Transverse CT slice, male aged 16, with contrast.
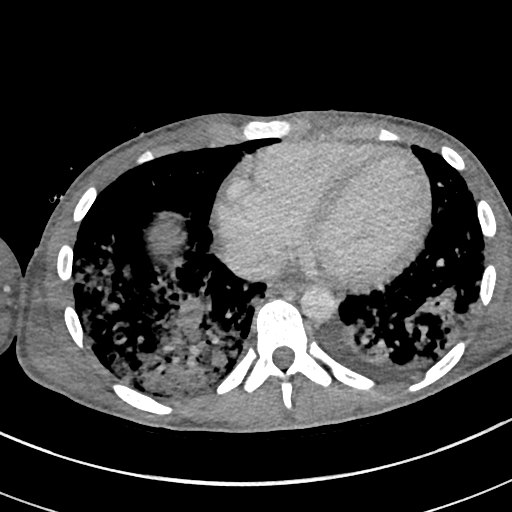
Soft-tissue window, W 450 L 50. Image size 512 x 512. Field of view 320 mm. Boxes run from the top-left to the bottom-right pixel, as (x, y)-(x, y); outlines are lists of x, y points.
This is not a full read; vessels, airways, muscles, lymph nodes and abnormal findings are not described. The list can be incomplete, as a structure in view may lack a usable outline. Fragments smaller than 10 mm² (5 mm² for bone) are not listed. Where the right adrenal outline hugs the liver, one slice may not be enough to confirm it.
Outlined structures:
Spinal canal: (273, 346)-(293, 367)
Right lung: outline (265, 138) (270, 141) (267, 145) (250, 153) (244, 152) (224, 177) (215, 193) (206, 224) (210, 234) (206, 252) (241, 279) (244, 290) (255, 283) (265, 286) (248, 303) (253, 314) (247, 334) (243, 337) (233, 327) (225, 330) (213, 318) (212, 297) (206, 292) (208, 275) (195, 291) (186, 291) (180, 285) (177, 271) (187, 261) (185, 252) (196, 248) (188, 242) (186, 222) (190, 218) (163, 209) (153, 213) (142, 229) (142, 239) (155, 279) (149, 290) (156, 302) (162, 297) (170, 307) (158, 319) (155, 311) (149, 316) (155, 330) (155, 343) (151, 350) (140, 348) (144, 337) (139, 335) (135, 347) (125, 349) (133, 355) (132, 358) (116, 352) (111, 362) (104, 364) (93, 348) (96, 342) (90, 334) (87, 314) (79, 314) (76, 310) (74, 291) (79, 285) (85, 292) (96, 290) (101, 293) (99, 318) (119, 310) (125, 301) (124, 296) (115, 290) (110, 297) (114, 264) (109, 258) (100, 258) (97, 267) (91, 263) (82, 271) (73, 270) (78, 230) (98, 195) (125, 172) (162, 156) with a hole (119, 320) (127, 325) (113, 331) (112, 326) with a hole (123, 335) (127, 337) (126, 341) (116, 345) (113, 339); about 77.3 cm² on this slice
Left lung: outline (413, 146) (439, 154) (464, 179) (475, 202) (483, 236) (484, 259) (478, 296) (464, 312) (455, 308) (457, 295) (451, 287) (428, 297) (420, 307) (423, 312) (438, 317) (441, 328) (447, 331) (443, 346) (438, 346) (432, 355) (415, 354) (406, 362) (397, 363) (390, 355) (392, 349) (382, 338) (376, 339) (371, 327) (360, 321) (345, 323) (340, 318) (339, 306) (349, 295) (367, 295) (382, 290) (424, 246) (431, 226) (432, 196) (428, 176) (413, 153); about 50.3 cm² on this slice
Heart: outline (290, 142) (391, 145) (405, 148) (415, 156) (429, 184) (429, 227) (419, 252) (390, 281) (369, 291) (296, 279) (254, 281) (237, 275) (216, 254) (210, 221) (223, 183) (246, 155) (273, 144); about 107.6 cm² on this slice
Esophagus: (270, 281)-(304, 301); about 2.2 cm² on this slice
Liver: (147, 219)-(185, 255); about 4.4 cm² on this slice
Skeleton: (57, 245)-(72, 279); outline (68, 307) (70, 307) (75, 312) (81, 326) (81, 347) (73, 339) (65, 322) (64, 314) (66, 308); outline (90, 188) (93, 188) (95, 190) (95, 198) (85, 214) (79, 220) (76, 221) (74, 219) (75, 207) (82, 196); outline (115, 385) (122, 385) (134, 390) (162, 405) (167, 406) (171, 410) (165, 414) (157, 414) (137, 408) (124, 401) (116, 393) (114, 389); (139, 152)-(152, 161); outline (250, 348) (253, 350) (255, 357) (251, 361) (241, 381) (229, 391) (224, 393) (218, 393) (218, 387) (245, 357); (244, 121)-(289, 138); outline (274, 300) (283, 300) (298, 311) (307, 340) (306, 353) (328, 375) (330, 378) (328, 385) (317, 383) (300, 371) (286, 374) (293, 363) (295, 354) (290, 347) (281, 345) (272, 352) (272, 361) (283, 376) (269, 375) (250, 392) (244, 388) (260, 357) (257, 349) (256, 318) (258, 312) (264, 305); (281, 383)-(291, 407); outline (312, 342) (314, 342) (324, 353) (334, 361) (349, 370) (367, 378) (373, 384) (368, 389) (358, 389) (340, 381) (334, 375) (332, 368) (327, 363) (310, 352) (310, 345); (379, 130)-(397, 140); outline (459, 343) (463, 343) (464, 345) (463, 352) (460, 358) (448, 371) (426, 386) (413, 391) (410, 390) (409, 388) (412, 385) (422, 381) (425, 378) (428, 370); outline (444, 146) (452, 149) (457, 153) (463, 161) (463, 168) (458, 169) (454, 167) (444, 158) (442, 154) (442, 148); (478, 200)-(495, 236); (480, 265)-(496, 304)
Outer skin contour: outline (306, 110) (371, 112) (421, 122) (454, 137) (479, 161) (511, 212) (510, 357) (425, 399) (373, 417) (313, 429) (230, 433) (220, 430) (172, 431) (100, 413) (36, 383) (11, 352) (1, 352) (1, 241) (19, 259) (27, 259) (59, 198) (100, 156) (142, 132) (195, 116) (213, 113) (275, 116)